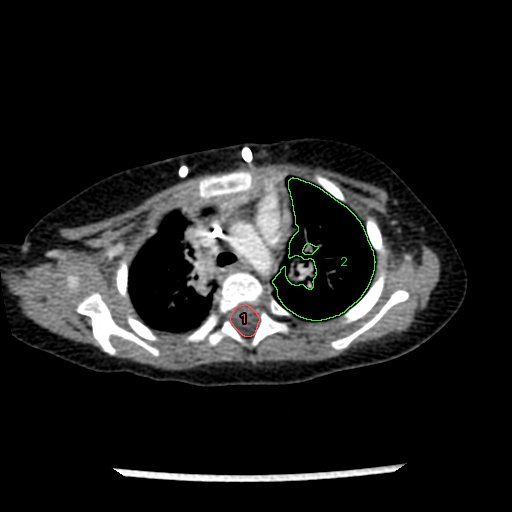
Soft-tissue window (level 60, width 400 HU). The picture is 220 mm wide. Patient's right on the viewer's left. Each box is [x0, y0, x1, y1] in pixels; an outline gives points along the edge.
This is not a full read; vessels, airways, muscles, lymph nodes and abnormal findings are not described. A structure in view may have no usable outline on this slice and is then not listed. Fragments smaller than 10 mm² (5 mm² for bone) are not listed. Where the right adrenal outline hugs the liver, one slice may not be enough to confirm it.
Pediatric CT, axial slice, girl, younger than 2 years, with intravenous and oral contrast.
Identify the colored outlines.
1: vertebral canal
2: left lung
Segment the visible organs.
Vertebral canal: [230, 304, 259, 336]
Right lung: outline 172,212 178,212 185,220 181,236 184,257 189,265 185,283 197,294 210,300 208,309 197,324 179,331 158,329 147,323 135,308 129,292 129,274 134,260
Left lung: outline 292,177 319,187 346,206 360,221 373,250 373,274 361,297 344,312 326,319 311,320 293,313 282,304 272,283 283,266 292,284 303,284 309,289 316,274 312,259 297,255 288,257 289,242 298,230 288,189 288,180
Thymus: [219, 194, 249, 221]
Esophagus: [230, 263, 244, 273]
Bone: outline 94,294 98,294 100,296 101,300 108,309 112,320 118,327 131,333 150,347 154,348 158,352 157,355 153,354 134,341 112,333 109,335 108,340 115,351 113,353 106,351 94,337 91,323 92,319 88,315 80,313 77,310 81,303; [118, 268, 126, 291]; [128, 318, 155, 340]; [189, 316, 215, 340]; [199, 173, 251, 197]; [209, 322, 241, 344]; [221, 273, 261, 311]; [253, 313, 286, 344]; [270, 300, 286, 314]; [320, 180, 341, 198]; outline 398,290 405,291 408,294 408,297 405,300 398,302 390,307 371,327 356,336 345,347 338,349 332,345 333,342 346,338 369,322 387,303 391,296; outline 382,276 383,285 380,295 376,302 364,315 357,319 348,321 346,314 366,295 373,285; [367, 221, 382, 249]
Body surface (skin): outline 310,139 347,144 380,160 429,211 453,245 465,273 463,296 451,314 421,340 386,357 335,367 297,379 202,383 187,379 161,381 125,370 90,369 29,345 13,333 4,300 1,245 20,244 37,222 55,208 93,184 138,166 244,143 287,144